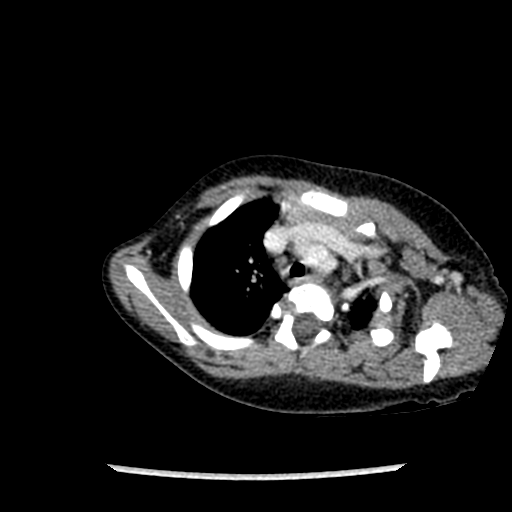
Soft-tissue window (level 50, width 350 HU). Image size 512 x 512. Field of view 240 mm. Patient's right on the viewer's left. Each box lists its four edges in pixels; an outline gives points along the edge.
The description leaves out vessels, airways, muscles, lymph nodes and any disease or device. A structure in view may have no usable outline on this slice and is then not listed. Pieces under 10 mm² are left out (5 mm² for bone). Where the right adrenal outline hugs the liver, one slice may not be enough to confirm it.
Transverse CT slice, 2 y, boy, IV contrast given.
On this slice:
| Label | Position |
|---|---|
| Right lung | outline (259, 201) (268, 202) (277, 210) (262, 233) (261, 245) (271, 269) (285, 289) (267, 309) (266, 316) (255, 330) (229, 333) (216, 326) (192, 297) (196, 249) (211, 228) (240, 208) with a hole (251, 253) (262, 262) (259, 269) (264, 273) (264, 290) (251, 294) (247, 300) (244, 297) (245, 286) (251, 266) (246, 260); 17.3 cm² |
| Thymus | left=286, top=208, right=321, bottom=221 |
| Esophagus | left=289, top=274, right=322, bottom=285 |
| Spinal canal | outline (306, 314) (312, 315) (317, 319) (319, 323) (319, 330) (314, 337) (304, 340) (296, 336) (294, 333) (293, 325) (295, 320) (299, 316) |
| Left lung | left=350, top=307, right=370, bottom=327 |
| Bones | outline (128, 265) (133, 266) (141, 273) (147, 287) (157, 302) (185, 330) (193, 340) (193, 344) (188, 345) (180, 339) (173, 325) (156, 305) (129, 279) (126, 271) (126, 267); outline (185, 249) (188, 249) (191, 252) (192, 267) (189, 283) (184, 288) (180, 284) (178, 278) (178, 262) (182, 252); outline (196, 326) (219, 336) (246, 339) (249, 342) (247, 345) (234, 349) (215, 348) (200, 336) (195, 329); left=209, top=197, right=240, bottom=224; left=272, top=304, right=280, bottom=317; left=275, top=314, right=296, bottom=348; outline (309, 283) (320, 287) (327, 294) (329, 301) (333, 307) (333, 313) (330, 319) (323, 320) (312, 311) (298, 311) (295, 303) (289, 299) (288, 296) (293, 288); outline (307, 192) (320, 192) (345, 202) (345, 213) (341, 216) (337, 216) (319, 210) (313, 205) (306, 204) (301, 198) (302, 195); left=315, top=330, right=330, bottom=341; left=359, top=222, right=374, bottom=235; left=372, top=327, right=392, bottom=346; left=380, top=293, right=391, bottom=311; outline (434, 323) (439, 324) (448, 332) (451, 338) (451, 344) (449, 347) (439, 347) (435, 350) (440, 359) (440, 366) (433, 377) (429, 381) (425, 381) (423, 375) (425, 364) (424, 363) (428, 358) (425, 353) (416, 350) (415, 342) (418, 334) (424, 330) (429, 329) |
| Skin surface | outline (256, 154) (292, 156) (395, 178) (437, 200) (462, 223) (488, 257) (507, 301) (489, 359) (467, 392) (446, 403) (406, 404) (364, 415) (303, 417) (263, 411) (203, 386) (125, 323) (104, 289) (102, 272) (108, 255) (153, 223) (202, 176) (230, 160) |